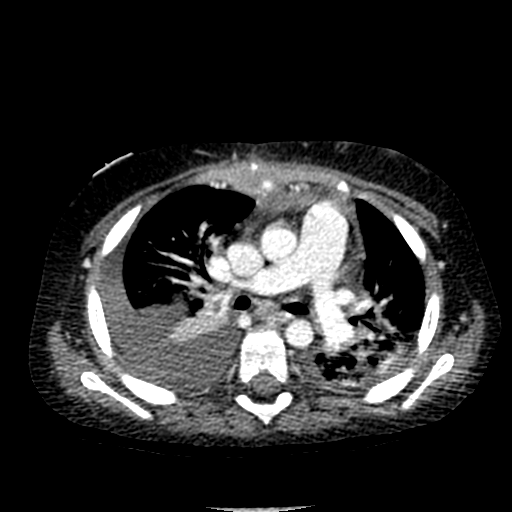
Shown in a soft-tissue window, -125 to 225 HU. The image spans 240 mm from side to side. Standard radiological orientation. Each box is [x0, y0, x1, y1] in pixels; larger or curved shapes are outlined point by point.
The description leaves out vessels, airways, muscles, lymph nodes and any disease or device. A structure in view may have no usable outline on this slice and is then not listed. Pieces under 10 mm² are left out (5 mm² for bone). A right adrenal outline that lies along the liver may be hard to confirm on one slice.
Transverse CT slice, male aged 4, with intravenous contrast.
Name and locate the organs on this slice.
Spinal canal at [251, 374, 277, 396]. The right lung is at outline 193,185 242,194 250,198 254,206 246,217 225,233 207,233 208,226 202,223 197,231 198,257 170,255 185,276 170,278 173,289 169,298 164,302 135,306 128,297 123,278 124,255 130,238 143,216 159,201; [192, 301, 199, 309]. Left lung: outline 358,199 372,204 392,221 422,265 426,282 425,306 420,325 408,340 395,336 394,329 382,315 380,305 362,284 360,267 364,254 355,214 355,202. The heart is at outline 310,198 337,201 355,216 362,242 355,269 332,287 298,297 263,297 242,287 232,275 227,258 229,242 238,227 268,206. Esophagus: [258, 303, 287, 323]. The skeleton is at outline 84,372 92,372 95,374 110,389 119,396 126,398 139,408 144,410 148,414 148,416 143,417 139,415 123,402 109,393 99,389 91,389 84,385 81,380 82,374; outline 92,291 96,293 101,302 103,316 109,337 109,355 106,354 98,344 90,326 88,314 88,301 90,293; outline 134,208 138,208 139,210 130,226 118,242 109,251 103,253 102,251 106,237 122,217; outline 125,376 130,376 166,390 173,397 173,401 170,403 163,404 153,403 139,397 124,382; outline 283,393 287,393 291,397 289,403 278,412 271,415 266,422 256,413 246,409 237,401 237,398 239,396 245,396 254,404 261,406 269,406 273,405 276,402 277,398; [240, 331, 285, 381]; [251, 164, 257, 169]; [264, 182, 269, 187]; [340, 183, 345, 189]; outline 407,370 410,372 411,376 404,386 395,394 381,401 371,402 367,399 370,391 375,386; outline 395,216 398,216 404,220 419,237 425,249 425,254 422,258 411,248 403,236 396,224 394,218; outline 445,354 449,354 453,358 453,363 451,367 446,372 433,379 419,393 411,404 405,407 403,404 420,387 430,374 437,361; [419, 297, 438, 351]. Outer skin contour: outline 279,140 344,140 386,147 429,168 456,195 473,230 499,311 495,343 469,394 447,415 414,429 331,443 259,449 201,448 137,441 85,427 58,413 44,398 32,377 28,344 48,244 59,219 76,194 103,166 133,152 178,143.